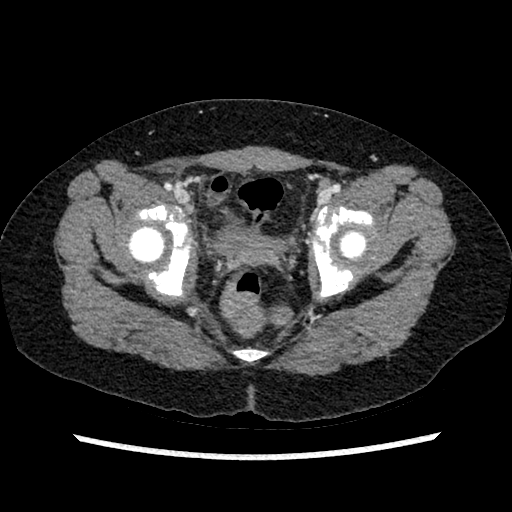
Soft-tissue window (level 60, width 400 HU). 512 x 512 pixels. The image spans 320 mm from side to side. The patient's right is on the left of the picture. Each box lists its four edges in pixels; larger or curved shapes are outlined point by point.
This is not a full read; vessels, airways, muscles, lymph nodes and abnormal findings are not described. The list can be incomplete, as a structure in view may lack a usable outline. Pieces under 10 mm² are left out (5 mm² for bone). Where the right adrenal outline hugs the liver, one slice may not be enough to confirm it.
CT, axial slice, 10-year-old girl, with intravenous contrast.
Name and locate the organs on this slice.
| Organ or tissue | Where |
|---|---|
| Head of the right femur | outline (145, 226) (152, 226) (156, 228) (161, 233) (165, 242) (162, 254) (153, 261) (142, 261) (136, 259) (131, 254) (129, 249) (129, 241) (133, 233) (139, 228) |
| Small bowel | outline (220, 172) (227, 173) (231, 180) (231, 189) (227, 199) (227, 206) (230, 210) (245, 221) (243, 224) (218, 221) (211, 214) (206, 205) (206, 187) (209, 181) |
| Bladder | outline (228, 224) (242, 226) (260, 235) (267, 235) (271, 238) (273, 244) (269, 247) (257, 247) (234, 254) (217, 253) (213, 251) (210, 246) (212, 236) (220, 226) |
| Rectum | outline (243, 268) (251, 268) (258, 274) (261, 280) (260, 299) (264, 305) (288, 301) (295, 309) (295, 314) (288, 323) (280, 327) (266, 327) (254, 340) (245, 340) (234, 335) (221, 318) (217, 307) (226, 279) |
| Large bowel | outline (256, 176) (276, 177) (282, 181) (285, 187) (285, 192) (279, 207) (269, 220) (259, 226) (257, 231) (250, 226) (248, 211) (234, 196) (234, 190) (242, 180) |
| Uterus with cervix | outline (257, 249) (269, 250) (272, 255) (271, 259) (266, 263) (258, 265) (243, 265) (239, 261) (238, 256) (240, 254) |
| Head of the left femur | outline (351, 229) (358, 229) (362, 231) (367, 238) (367, 246) (364, 254) (361, 257) (354, 260) (344, 258) (340, 254) (338, 247) (340, 237) (346, 231) |
| Remaining bones | outline (159, 205) (162, 205) (167, 212) (164, 220) (152, 219) (149, 216) (146, 219) (142, 219) (140, 217) (139, 213) (142, 210) (153, 208); outline (171, 214) (173, 215) (172, 217) (175, 222) (183, 223) (187, 227) (187, 232) (180, 246) (182, 248) (186, 245) (189, 246) (189, 257) (182, 278) (182, 291) (180, 295) (169, 295) (158, 291) (155, 282) (148, 277) (148, 275) (152, 272) (159, 274) (166, 270) (170, 262) (170, 257) (174, 247) (173, 234) (165, 225) (170, 220) (169, 216); left=234, top=350, right=266, bottom=361; outline (325, 206) (327, 207) (327, 211) (323, 225) (328, 226) (332, 222) (332, 215) (334, 213) (338, 215) (340, 207) (347, 210) (366, 212) (371, 216) (371, 223) (364, 224) (345, 221) (341, 224) (339, 222) (337, 224) (337, 229) (329, 238) (329, 256) (331, 264) (336, 266) (339, 270) (349, 270) (352, 274) (352, 278) (347, 283) (347, 287) (344, 290) (331, 295) (322, 296) (320, 294) (322, 284) (315, 259) (313, 243) (316, 241) (324, 248) (326, 247) (325, 243) (316, 233) (320, 224) (318, 214) |
| Body surface (skin) | outline (220, 98) (283, 100) (349, 114) (409, 142) (456, 176) (482, 202) (510, 240) (510, 297) (496, 327) (455, 355) (419, 391) (361, 413) (304, 423) (279, 423) (251, 413) (191, 417) (163, 411) (63, 379) (31, 361) (16, 342) (1, 297) (1, 229) (41, 180) (101, 136) (165, 108) |